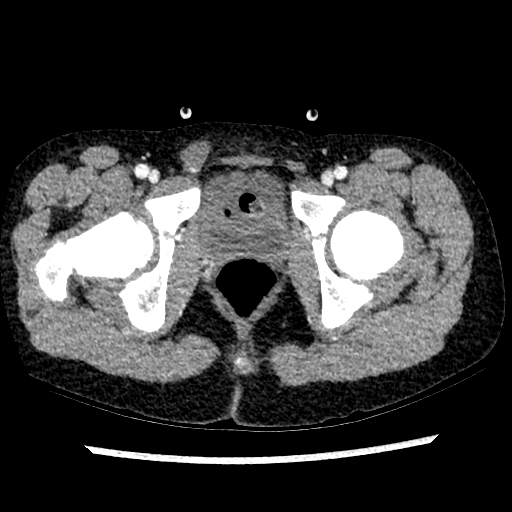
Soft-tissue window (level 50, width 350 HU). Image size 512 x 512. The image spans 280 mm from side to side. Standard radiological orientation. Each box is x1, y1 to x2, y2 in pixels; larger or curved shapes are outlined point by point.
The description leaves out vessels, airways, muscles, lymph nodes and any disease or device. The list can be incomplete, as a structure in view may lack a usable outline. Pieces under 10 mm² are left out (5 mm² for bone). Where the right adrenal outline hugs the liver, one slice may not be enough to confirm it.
CT, axial slice, male aged 9, IV contrast given.
Structures:
The large intestine is at outline [243, 191, 253, 192, 262, 201, 263, 213, 259, 217, 253, 219, 246, 217, 240, 213, 235, 217, 226, 218, 223, 214, 224, 208, 235, 203, 238, 194]. Urinary bladder at outline [231, 169, 263, 170, 283, 182, 288, 238, 288, 252, 284, 260, 273, 261, 251, 252, 222, 257, 210, 257, 204, 252, 200, 222, 206, 182, 213, 175] with a hole [245, 187, 251, 187, 263, 197, 266, 206, 264, 216, 255, 221, 239, 217, 225, 220, 220, 209, 234, 201, 236, 192]. Rectum at outline [242, 254, 252, 255, 270, 263, 276, 269, 279, 277, 273, 294, 245, 324, 231, 313, 212, 282, 212, 272, 220, 261]. The right proximal femur is at outline [126, 212, 146, 225, 151, 234, 153, 247, 145, 263, 122, 277, 81, 275, 72, 271, 65, 283, 66, 298, 56, 301, 49, 297, 38, 282, 36, 264, 39, 259, 57, 242, 82, 234, 104, 220]. Left femoral head: outline [361, 210, 376, 212, 388, 218, 399, 230, 403, 241, 403, 250, 398, 261, 389, 270, 373, 278, 359, 278, 346, 273, 335, 262, 331, 247, 332, 233, 338, 222, 349, 214]. Other bones at outline [194, 187, 200, 192, 198, 207, 191, 216, 179, 223, 173, 238, 174, 249, 166, 282, 164, 322, 156, 330, 148, 332, 132, 324, 119, 295, 128, 282, 150, 272, 159, 260, 159, 232, 145, 203, 150, 199]; outline [294, 191, 300, 191, 314, 195, 337, 196, 342, 198, 345, 203, 328, 224, 327, 231, 325, 233, 320, 232, 316, 236, 313, 236, 308, 226, 298, 218, 293, 211, 292, 192]; outline [324, 237, 326, 239, 324, 257, 328, 267, 338, 277, 348, 278, 355, 284, 363, 285, 372, 294, 371, 299, 354, 311, 345, 323, 333, 328, 327, 328, 321, 321, 321, 285, 312, 246, 312, 240]. The skin surface is at outline [209, 121, 266, 124, 314, 134, 408, 136, 429, 142, 451, 155, 466, 170, 483, 197, 501, 263, 505, 307, 499, 332, 489, 352, 469, 369, 399, 403, 297, 427, 247, 427, 233, 423, 193, 425, 163, 421, 79, 397, 35, 377, 20, 354, 1, 299, 1, 213, 20, 163, 43, 143, 72, 132, 163, 130, 189, 122].